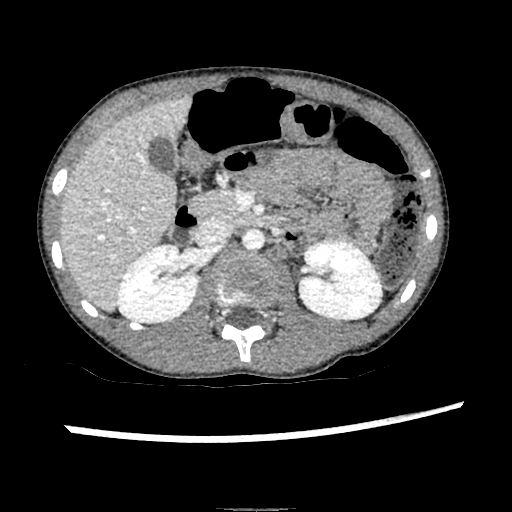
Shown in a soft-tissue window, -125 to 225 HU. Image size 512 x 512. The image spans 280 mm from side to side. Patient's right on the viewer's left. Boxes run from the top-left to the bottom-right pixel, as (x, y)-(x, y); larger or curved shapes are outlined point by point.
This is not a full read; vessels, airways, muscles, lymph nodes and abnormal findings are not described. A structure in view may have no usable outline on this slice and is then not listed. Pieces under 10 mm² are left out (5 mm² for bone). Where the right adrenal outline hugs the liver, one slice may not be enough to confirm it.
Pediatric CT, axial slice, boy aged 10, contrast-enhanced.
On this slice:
- Liver: outline (179, 97) (188, 97) (190, 103) (184, 124) (175, 139) (169, 133) (157, 133) (149, 139) (145, 150) (153, 169) (175, 186) (171, 218) (161, 239) (125, 269) (117, 286) (115, 308) (105, 311) (82, 293) (64, 257) (61, 213) (68, 180) (82, 155) (110, 126) (138, 110)
- Right kidney: outline (161, 245) (174, 246) (178, 254) (171, 265) (156, 272) (149, 281) (156, 283) (179, 276) (193, 275) (197, 281) (195, 294) (187, 309) (178, 317) (156, 323) (134, 321) (124, 316) (118, 307) (118, 293) (122, 279) (139, 257)
- Gallbladder: outline (160, 134) (166, 134) (169, 136) (177, 152) (178, 166) (176, 172) (173, 175) (165, 175) (158, 171) (153, 166) (148, 156) (148, 145) (150, 141)
- Duodenum: outline (182, 204) (186, 204) (189, 206) (192, 213) (197, 218) (193, 231) (194, 242) (189, 246) (179, 246) (170, 241) (167, 237) (167, 232) (174, 217) (174, 214) (177, 208)
- Large intestine: outline (241, 76) (265, 78) (274, 87) (291, 90) (297, 98) (336, 105) (347, 113) (336, 124) (331, 141) (326, 145) (274, 141) (240, 147) (218, 155) (199, 174) (187, 176) (182, 168) (181, 149) (189, 137) (187, 119) (192, 96) (203, 88) (220, 88); outline (398, 174) (411, 174) (419, 183) (423, 201) (423, 235) (415, 264) (399, 286) (386, 291) (374, 259) (382, 227) (390, 214) (393, 176)
- Pancreas: outline (212, 191) (220, 191) (231, 194) (234, 197) (235, 207) (241, 212) (253, 212) (257, 223) (253, 226) (240, 226) (231, 223) (223, 217) (218, 216) (209, 217) (199, 222) (199, 218) (194, 213) (192, 206) (188, 201) (197, 194)
- Small intestine: outline (351, 115) (361, 116) (385, 131) (401, 150) (409, 170) (391, 175) (388, 212) (371, 258) (343, 238) (315, 241) (300, 257) (292, 258) (283, 247) (279, 229) (288, 217) (282, 213) (267, 214) (265, 205) (257, 203) (252, 192) (233, 187) (223, 175) (220, 160) (234, 150) (274, 143) (329, 146) (336, 126) with a hole (314, 188) (329, 197) (345, 200) (347, 205) (322, 209) (304, 195)
- Spinal canal: outline (241, 305) (250, 306) (254, 308) (258, 313) (258, 320) (256, 323) (246, 329) (239, 329) (233, 326) (228, 319) (230, 312) (234, 308)
- Left kidney: outline (332, 239) (345, 240) (356, 246) (379, 277) (381, 301) (365, 317) (346, 320) (315, 313) (300, 297) (301, 278) (311, 276) (326, 282) (333, 272) (328, 267) (309, 265) (304, 259) (305, 251) (317, 242)
- Bones: (51, 241)-(62, 267); (52, 169)-(66, 194); (81, 300)-(97, 316); (130, 322)-(141, 329); outline (227, 324) (239, 330) (244, 330) (252, 326) (258, 325) (263, 330) (263, 336) (257, 340) (254, 340) (250, 346) (249, 361) (241, 360) (236, 343) (232, 339) (225, 339) (222, 337) (221, 332) (224, 326); (400, 280)-(415, 302); (425, 215)-(437, 239)
- Skin surface: outline (207, 67) (303, 70) (350, 82) (396, 106) (428, 144) (445, 187) (449, 216) (447, 248) (439, 273) (423, 302) (409, 320) (379, 347) (344, 359) (320, 373) (292, 379) (243, 375) (212, 379) (161, 377) (142, 371) (107, 351) (74, 321) (62, 305) (44, 267) (37, 237) (40, 190) (59, 145) (73, 126) (116, 88) (151, 76)